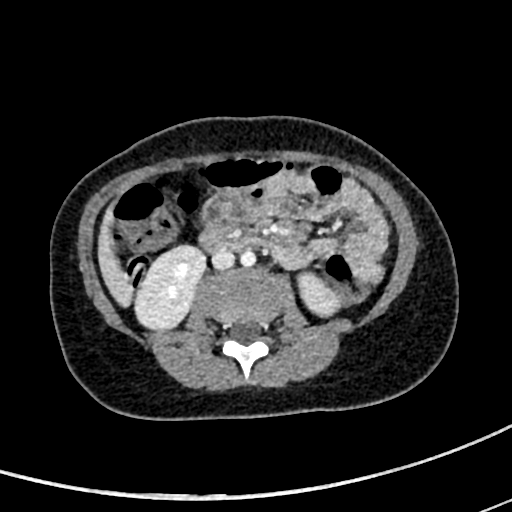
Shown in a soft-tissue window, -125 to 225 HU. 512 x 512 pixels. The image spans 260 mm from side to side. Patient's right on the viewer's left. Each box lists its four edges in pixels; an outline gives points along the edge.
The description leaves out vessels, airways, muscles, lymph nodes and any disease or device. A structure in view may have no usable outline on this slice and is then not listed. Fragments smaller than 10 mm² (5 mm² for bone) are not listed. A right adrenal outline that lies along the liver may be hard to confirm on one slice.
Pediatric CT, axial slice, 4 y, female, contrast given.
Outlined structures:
Spinal canal: left=230, top=323, right=260, bottom=343
Liver: outline (112, 202) (114, 205) (109, 218) (108, 235) (113, 255) (131, 286) (131, 301) (126, 306) (122, 306) (109, 290) (99, 263) (98, 241) (100, 230) (106, 211)
Duodenum: outline (244, 237) (260, 238) (271, 241) (281, 246) (298, 249) (308, 258) (309, 261) (304, 267) (297, 269) (286, 269) (276, 260) (267, 247) (258, 249) (250, 244) (240, 251) (219, 250) (213, 253) (208, 253) (204, 249) (204, 246) (210, 242) (223, 241) (235, 243)
Small intestine: outline (314, 164) (332, 166) (353, 177) (368, 191) (385, 217) (389, 230) (387, 249) (382, 259) (385, 272) (375, 288) (354, 273) (339, 249) (312, 258) (297, 247) (269, 239) (274, 233) (282, 236) (290, 233) (285, 225) (275, 221) (264, 228) (237, 226) (225, 236) (232, 241) (213, 239) (199, 244) (200, 232) (194, 222) (203, 203) (214, 193) (252, 188) (284, 170) (299, 171) with a hole (288, 189) (296, 193) (312, 193) (320, 202) (298, 211) (288, 197) with a hole (340, 206) (366, 218) (370, 222) (369, 230) (349, 234) (342, 245) (335, 237) (317, 238) (304, 247) (298, 245) (311, 230) (312, 221) (324, 220)
Large intestine: outline (162, 173) (171, 173) (195, 184) (200, 189) (201, 199) (187, 228) (177, 239) (154, 253) (141, 281) (134, 288) (112, 247) (111, 217) (119, 197) (128, 188); left=198, top=157, right=293, bottom=189; outline (335, 254) (342, 256) (347, 262) (354, 276) (367, 284) (370, 288) (371, 291) (369, 295) (362, 301) (352, 305) (342, 304) (334, 291) (323, 278) (322, 274) (324, 264) (330, 256)
Right kidney: outline (178, 246) (198, 249) (205, 257) (205, 267) (197, 283) (191, 305) (182, 319) (166, 330) (152, 329) (145, 326) (136, 314) (138, 289) (151, 264) (164, 253)
Left kidney: left=296, top=270, right=341, bottom=318
Skeleton: outline (227, 341) (234, 341) (246, 347) (254, 342) (260, 341) (267, 346) (268, 351) (265, 355) (256, 358) (252, 362) (249, 368) (248, 375) (246, 377) (239, 361) (235, 357) (227, 355) (223, 352) (224, 344)
Outer skin contour: outline (258, 115) (299, 116) (341, 128) (387, 157) (427, 197) (449, 237) (458, 276) (457, 321) (447, 351) (434, 370) (408, 392) (384, 403) (359, 409) (202, 421) (147, 420) (116, 413) (82, 388) (70, 372) (60, 349) (50, 306) (49, 278) (50, 237) (56, 215) (82, 177) (150, 134) (195, 118)